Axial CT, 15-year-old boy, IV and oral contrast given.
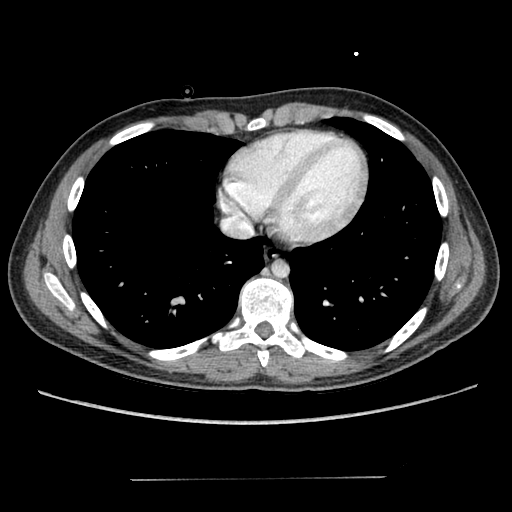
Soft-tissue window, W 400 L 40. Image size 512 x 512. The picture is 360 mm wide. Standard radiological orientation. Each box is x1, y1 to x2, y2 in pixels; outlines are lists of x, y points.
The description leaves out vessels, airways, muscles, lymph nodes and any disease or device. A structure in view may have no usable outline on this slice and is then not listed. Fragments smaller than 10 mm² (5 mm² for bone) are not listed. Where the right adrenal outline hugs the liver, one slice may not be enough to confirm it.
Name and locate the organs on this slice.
[{"structure": "vertebral canal", "location": ["outline [263, 321, 269, 322, 274, 330, 274, 332, 270, 336, 265, 338, 261, 337, 254, 331, 254, 328, 260, 322]"]},
{"structure": "right lung", "location": ["outline [160, 130, 202, 132, 240, 143, 217, 172, 213, 185, 213, 224, 233, 240, 258, 237, 263, 240, 263, 266, 241, 285, 235, 310, 228, 321, 202, 337, 174, 347, 145, 345, 131, 339, 111, 323, 82, 281, 72, 235, 74, 213, 86, 180, 100, 159, 118, 144] with a hole [176, 295, 182, 295, 186, 303, 177, 307, 174, 317, 168, 316, 169, 300]"]},
{"structure": "left lung", "location": ["outline [333, 118, 364, 122, 400, 142, 427, 175, 441, 222, 433, 276, 419, 306, 394, 333, 362, 349, 340, 349, 311, 339, 296, 318, 294, 292, 290, 284, 291, 253, 297, 248, 322, 242, 344, 229, 366, 199, 370, 155, 357, 138, 334, 125, 331, 122] with a hole [381, 285, 384, 286, 382, 290, 389, 296, 388, 298, 384, 298, 378, 293, 377, 289] with a hole [324, 298, 334, 305, 325, 308, 321, 304]"]},
{"structure": "heart", "location": ["outline [287, 129, 336, 131, 358, 143, 368, 168, 366, 191, 360, 206, 344, 227, 302, 246, 287, 246, 263, 233, 246, 239, 225, 235, 219, 227, 217, 202, 228, 159, 244, 145]"]},
{"structure": "esophagus", "location": ["outline [266, 246, 276, 247, 283, 251, 280, 255, 271, 261, 267, 262, 264, 255, 264, 248]"]},
{"structure": "bone", "location": ["outline [45, 274, 51, 274, 57, 279, 62, 288, 73, 302, 74, 305, 72, 309, 70, 309, 53, 294, 46, 283, 46, 279, 48, 279, 49, 277, 47, 275, 44, 276]", "outline [67, 235, 70, 237, 75, 250, 75, 263, 71, 267, 68, 265, 63, 253, 63, 240]", "outline [78, 178, 82, 179, 83, 188, 75, 207, 73, 209, 69, 209, 67, 205, 67, 200, 72, 186]", "outline [83, 293, 87, 295, 96, 305, 102, 315, 105, 326, 98, 322, 87, 309, 82, 301, 81, 295]", "outline [146, 123, 151, 124, 150, 128, 146, 131, 117, 143, 111, 142, 112, 138, 121, 131, 139, 124]", "outline [203, 339, 204, 340, 198, 345, 193, 353, 175, 360, 160, 360, 153, 357, 150, 354, 153, 351, 177, 348]", "outline [260, 278, 278, 282, 290, 293, 292, 301, 285, 328, 302, 346, 303, 341, 307, 339, 339, 350, 345, 356, 339, 360, 331, 360, 305, 348, 300, 357, 295, 357, 278, 344, 251, 342, 243, 343, 235, 349, 220, 349, 220, 341, 218, 339, 214, 341, 213, 337, 218, 333, 223, 337, 244, 326, 246, 322, 242, 313, 241, 295, 247, 284] with a hole [260, 322, 269, 323, 274, 328, 274, 332, 267, 338, 261, 338, 253, 330]", "x1=248 y1=118 x2=265 y2=129", "x1=257 y1=350 x2=268 y2=366", "outline [366, 116, 378, 118, 393, 126, 402, 135, 402, 138, 399, 139, 394, 137, 374, 124, 368, 122, 365, 119]", "outline [422, 309, 425, 310, 425, 313, 418, 326, 402, 342, 393, 349, 387, 351, 386, 350, 396, 333, 416, 313]", "outline [434, 178, 437, 178, 443, 186, 448, 201, 448, 210, 447, 213, 444, 215, 439, 211, 436, 202, 433, 187]", "outline [443, 244, 447, 245, 448, 258, 444, 274, 439, 279, 436, 275, 435, 267, 440, 247]"]},
{"structure": "body surface (skin)", "location": ["outline [318, 86, 360, 90, 394, 104, 424, 125, 460, 168, 487, 220, 499, 263, 495, 299, 485, 317, 473, 329, 418, 365, 361, 387, 327, 393, 270, 393, 253, 389, 214, 393, 165, 387, 118, 375, 48, 343, 24, 322, 8, 285, 10, 251, 38, 188, 59, 158, 83, 133, 109, 116, 153, 100, 186, 94, 200, 97, 249, 96]"]}]